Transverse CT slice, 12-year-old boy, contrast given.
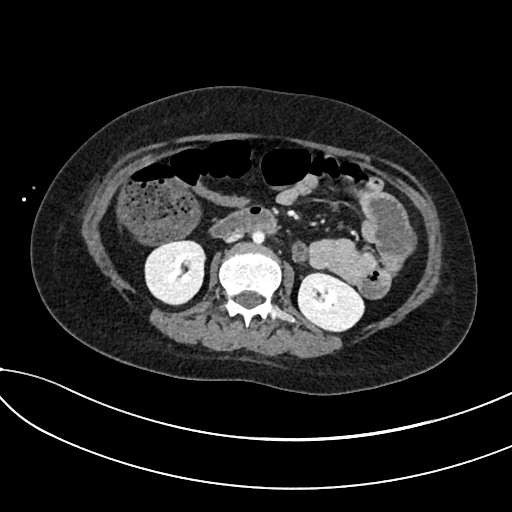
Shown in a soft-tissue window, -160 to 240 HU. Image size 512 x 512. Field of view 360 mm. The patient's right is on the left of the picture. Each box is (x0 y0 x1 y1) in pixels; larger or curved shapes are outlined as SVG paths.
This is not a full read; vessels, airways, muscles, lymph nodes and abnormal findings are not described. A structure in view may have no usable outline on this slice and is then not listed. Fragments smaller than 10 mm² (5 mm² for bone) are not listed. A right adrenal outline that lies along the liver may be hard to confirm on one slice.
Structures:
The spinal canal is at (237 290 261 308). The liver is at (117 219 121 231). The duodenum is at (209 205 277 239). Small intestine at outline M224 139L244 140L251 144L253 148L251 169L240 178H216L205 175L201 177L200 182L204 187L221 194L248 196L250 201L242 206H226L200 196L174 173L169 162L170 155L178 150L201 148Z; outline M279 147L305 148L316 156L326 153L338 160L359 164L382 180L383 190L400 202L417 244L385 296L369 299L336 274L311 266V244L340 237L352 241L357 250L369 252L380 266L384 262L376 246L363 238L361 224L364 217L360 202L343 189L339 179H323L318 188L302 195L292 205L275 202L279 192L263 181L258 160L266 151Z. Large intestine at outline M152 162L167 165L196 196L202 208V218L196 229L182 238L156 246L140 243L117 214V200L123 184Z; (290 240 308 264). The right kidney is at outline M179 240L193 241L203 248L206 256L203 263L204 275L201 286L188 301L181 305H171L151 293L146 284L144 267L152 251L159 246Z. Left kidney: outline M313 273L328 274L345 282L362 298L364 312L351 328L331 332L319 327L301 312L297 301L298 291L302 281Z. The skeleton is at outline M250 253L261 254L278 265L281 274L279 284L272 292L269 302L281 312L288 314L291 318L289 321L273 317L270 312L264 318L257 313L250 318L246 325L244 316L241 313L238 312L232 316L229 314L226 307L229 300L246 309H251L264 303L267 299L254 289H243L229 295L220 280V269L226 261L236 255Z. The outer skin contour is at outline M212 86H249L321 96L350 104L398 130L433 161L449 183L463 212L477 278L473 319L464 338L449 356L431 369L389 385L337 395H313L251 381H199L136 369L96 353L58 323L38 292L30 260L34 220L50 184L68 159L115 118L166 96Z.